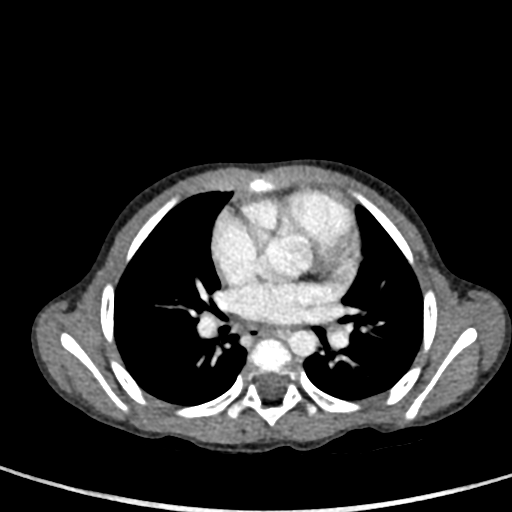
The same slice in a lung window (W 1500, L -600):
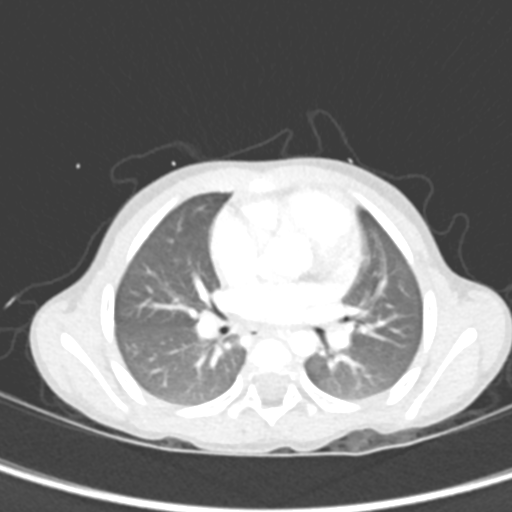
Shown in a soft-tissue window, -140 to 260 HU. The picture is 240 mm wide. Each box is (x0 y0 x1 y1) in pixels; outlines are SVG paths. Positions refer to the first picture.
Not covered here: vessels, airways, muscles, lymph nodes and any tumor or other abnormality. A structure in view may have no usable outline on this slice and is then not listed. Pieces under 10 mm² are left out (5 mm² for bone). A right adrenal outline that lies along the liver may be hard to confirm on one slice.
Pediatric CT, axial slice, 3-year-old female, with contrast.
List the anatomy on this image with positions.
Spinal canal: (258 374 286 399). Right lung: outline M212 191L231 194L215 218L210 237V255L219 286L209 293L199 283V296L208 308L198 314L191 313L197 318L196 331L204 340L215 338L221 327H229L246 351L245 362L231 386L216 397L194 405L171 403L143 389L127 369L114 336V297L127 265L165 215L185 199Z. Left lung at outline M359 208L376 220L413 272L421 294L422 330L411 363L391 386L362 397H341L315 385L306 373L304 363L317 354L327 360L330 369L340 362L353 368L357 365L344 351L357 328L356 320L367 312L345 303L344 297L365 259L357 216Z with a hole M368 323L373 326L368 333L357 330L360 325Z. Heart: outline M301 189L334 198L347 209L355 225L360 255L357 268L339 298L343 314L327 322L274 324L245 319L235 312L226 311L221 298L222 281L212 255L214 228L220 212L231 206L276 198Z. Esophagus at (246 324 273 340). Bones at outline M63 333L69 335L83 350L110 389L125 405V410L119 407L108 395L90 369L62 345L61 335Z; (100 285 113 341); outline M112 362L117 363L128 373L138 387L141 396L145 402L144 403L136 401L124 389L114 373L112 368Z; outline M173 199L175 200V202L155 224L128 259V251L134 238L139 231L151 217Z; outline M238 376H241L242 379V386L239 393L224 408L218 412L211 415L193 417H186L178 413L179 411L185 408L204 404L221 396L233 386Z; outline M251 385L255 388L260 400L259 406L262 409L281 407L283 405V400L288 390V387L290 385H293L295 387L300 396V399L284 412L272 425L253 407L249 405H244L237 412L235 417L230 416L228 411L235 405L240 406L242 404L244 398L247 395L248 388Z; (250 179 273 191); (251 340 290 371); outline M301 372H303L307 379L320 391L339 400L354 404L358 407L354 410L345 412H332L324 409L303 387L300 381Z; outline M355 195H360L366 199L394 225L408 245L412 255L411 261L404 254L390 234L375 216Z; outline M415 368L419 369V373L412 386L399 400L389 404L387 402L390 397L392 388L409 371Z; outline M468 328H473L475 330V339L452 358L422 400L415 415L411 418H408L406 416V413L414 401L429 384L458 338Z; (424 292 436 349). The skin surface is at outline M298 158L341 162L394 188L413 207L447 266L462 278L492 292L510 307V357L464 407L428 425L389 433L355 431L311 451L283 449L236 455L207 451L176 439L142 437L111 427L83 413L52 388L38 366L32 347V328L36 317L51 300L88 270L114 221L135 196L161 178L191 166L212 162L270 163Z.